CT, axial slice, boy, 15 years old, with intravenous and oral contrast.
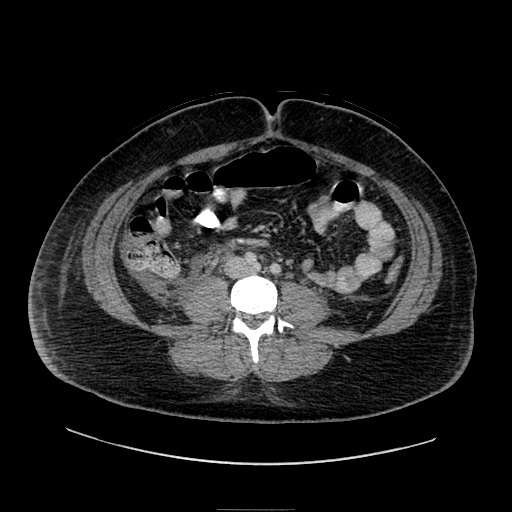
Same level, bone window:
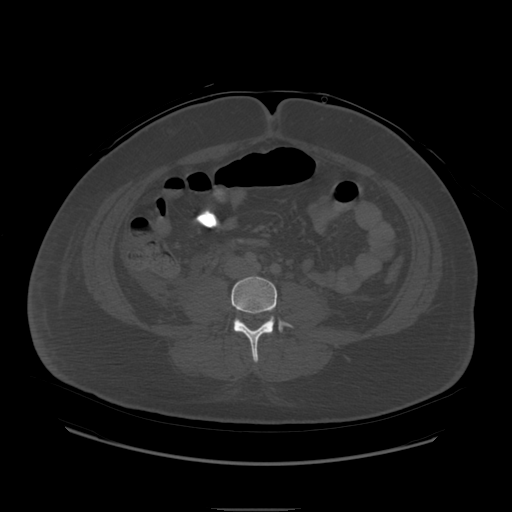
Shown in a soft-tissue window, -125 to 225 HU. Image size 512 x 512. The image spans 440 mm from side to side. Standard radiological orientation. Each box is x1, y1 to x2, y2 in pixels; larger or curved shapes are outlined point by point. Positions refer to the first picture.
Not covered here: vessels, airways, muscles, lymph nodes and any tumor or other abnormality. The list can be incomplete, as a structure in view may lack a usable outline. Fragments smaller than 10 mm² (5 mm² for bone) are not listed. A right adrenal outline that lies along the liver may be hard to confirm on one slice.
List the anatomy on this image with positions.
[{"structure": "large intestine", "location": ["x1=121 y1=214 x2=181 y2=278", "outline [274, 144, 292, 144, 307, 151, 318, 162, 314, 176, 299, 185, 275, 188, 223, 188, 214, 183, 211, 171, 219, 164, 250, 150]", "outline [400, 255, 402, 255, 404, 258, 395, 280, 391, 283, 384, 283, 384, 279, 388, 268, 391, 263]"], "area": "47.9 cm²"},
{"structure": "small intestine", "location": ["outline [196, 169, 207, 171, 216, 188, 244, 189, 246, 191, 246, 197, 236, 211, 238, 226, 223, 231, 207, 233, 200, 231, 193, 218, 208, 204, 211, 196, 208, 193, 187, 191, 167, 204, 171, 232, 165, 237, 160, 234, 149, 217, 150, 202, 166, 176, 171, 174, 183, 176]", "x1=231 y1=238 x2=269 y2=246", "outline [342, 178, 353, 179, 362, 186, 362, 198, 379, 208, 381, 218, 390, 223, 397, 235, 394, 257, 383, 261, 383, 268, 379, 272, 347, 294, 312, 281, 302, 271, 306, 258, 315, 261, 314, 269, 320, 274, 326, 270, 339, 270, 345, 265, 352, 265, 357, 254, 371, 247, 366, 239, 367, 231, 357, 224, 351, 208, 333, 220, 319, 235, 314, 229, 307, 204, 326, 195]"], "area": "66.0 cm²"},
{"structure": "bones", "location": ["x1=230 y1=276 x2=277 y2=313", "outline [271, 316, 273, 316, 274, 320, 273, 329, 271, 333, 263, 333, 258, 338, 258, 360, 255, 362, 251, 355, 251, 346, 249, 339, 243, 333, 234, 331, 233, 321, 237, 318, 250, 329, 257, 329]", "x1=278 y1=320 x2=292 y2=331"]},
{"structure": "skin surface", "location": ["outline [220, 96, 250, 96, 271, 109, 294, 97, 352, 108, 392, 129, 430, 166, 450, 194, 465, 224, 477, 270, 473, 347, 465, 369, 452, 385, 413, 405, 361, 419, 322, 423, 235, 423, 176, 417, 125, 407, 70, 385, 49, 371, 32, 340, 28, 321, 28, 288, 38, 252, 60, 207, 80, 179, 131, 134, 169, 112]"]}]